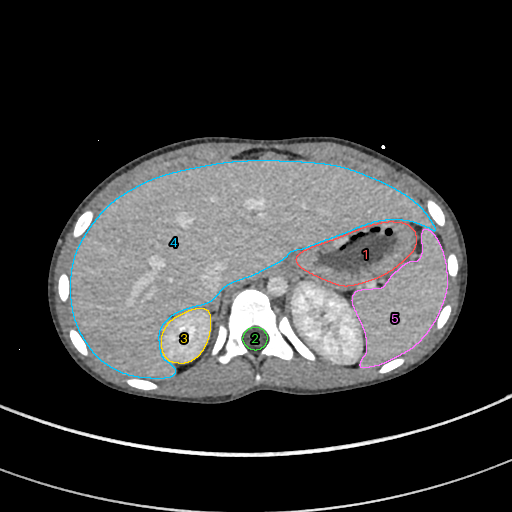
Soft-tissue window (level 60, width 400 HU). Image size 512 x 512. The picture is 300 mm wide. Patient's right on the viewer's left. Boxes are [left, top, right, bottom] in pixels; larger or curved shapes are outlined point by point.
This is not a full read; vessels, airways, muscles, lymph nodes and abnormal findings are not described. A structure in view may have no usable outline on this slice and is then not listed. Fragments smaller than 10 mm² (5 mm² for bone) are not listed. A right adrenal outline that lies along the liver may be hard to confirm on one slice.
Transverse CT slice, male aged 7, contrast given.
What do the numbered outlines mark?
1: stomach
2: spinal canal
3: right kidney
4: liver
5: spleen
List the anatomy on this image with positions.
[{"structure": "liver", "location": ["outline 247,160 314,162 354,170 408,196 427,214 435,230 408,220 374,221 291,251 258,273 228,284 211,301 175,313 162,325 158,336 161,355 175,368 170,377 128,375 101,361 80,334 70,299 74,255 91,224 116,198 148,180 189,168"]},
{"structure": "right kidney", "location": ["outline 195,308 204,308 208,310 210,314 210,331 207,342 200,354 191,361 184,363 169,361 164,356 161,348 162,332 167,323 174,317"]},
{"structure": "right adrenal gland", "location": ["[209, 298, 219, 319]"]},
{"structure": "spinal canal", "location": ["outline 251,327 259,327 263,329 267,335 266,343 260,349 250,349 244,344 242,340 244,332"]},
{"structure": "left kidney", "location": ["outline 303,280 331,290 342,297 352,309 362,337 361,354 354,363 341,364 325,358 308,345 298,333 292,316 291,299 295,286"]},
{"structure": "stomach", "location": ["outline 388,221 408,224 415,231 416,244 401,263 377,278 354,285 338,285 309,273 296,262 296,256 303,250 360,228"]},
{"structure": "left adrenal gland", "location": ["[305, 276, 323, 284]"]},
{"structure": "spleen", "location": ["outline 423,229 435,235 446,263 447,288 439,313 427,333 412,348 379,365 360,367 366,352 366,338 352,305 352,295 357,290 382,287 402,265 416,261 422,252"]},
{"structure": "skeleton", "location": ["[58, 274, 68, 300]", "[70, 330, 87, 355]", "[74, 211, 92, 236]", "[127, 379, 156, 390]", "[212, 326, 226, 354]", "outline 249,289 257,290 267,296 270,309 275,315 275,326 278,329 281,320 285,317 294,334 312,353 314,357 312,360 304,357 288,337 281,332 281,337 292,351 291,358 283,359 262,353 270,337 262,327 256,324 248,327 241,335 241,342 246,349 245,353 232,356 226,363 219,360 227,353 226,345 230,334 229,322 232,304 238,294", "[380, 358, 403, 373]", "[428, 201, 444, 225]", "[437, 305, 450, 328]", "[447, 254, 458, 276]"]},
{"structure": "outer skin contour", "location": ["outline 213,136 255,140 306,136 340,138 381,152 426,182 452,211 463,236 467,260 461,309 437,350 412,370 366,387 314,395 257,391 221,403 178,403 132,397 105,385 84,370 60,339 48,301 50,263 62,230 81,202 128,162 175,142"]}]